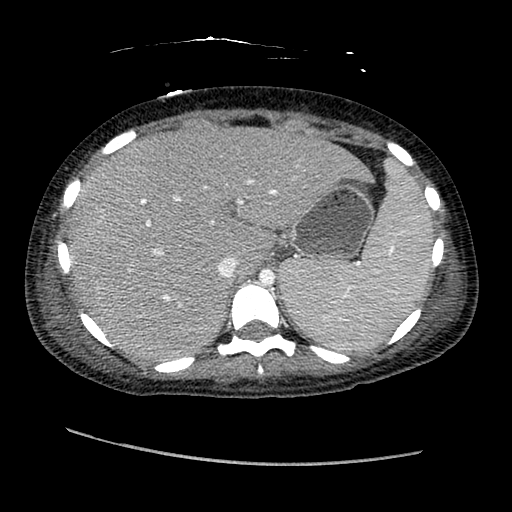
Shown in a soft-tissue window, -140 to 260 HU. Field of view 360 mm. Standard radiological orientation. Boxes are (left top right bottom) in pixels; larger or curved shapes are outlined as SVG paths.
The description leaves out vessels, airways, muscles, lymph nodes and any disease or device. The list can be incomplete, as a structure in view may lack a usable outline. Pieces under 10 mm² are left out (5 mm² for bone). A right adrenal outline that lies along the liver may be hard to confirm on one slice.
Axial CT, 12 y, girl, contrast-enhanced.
Outlined structures:
Liver at outline M201 126L260 127L328 141L356 157L367 167L373 179L370 183H334L300 212L276 239L262 262L235 289L223 324L209 344L193 354L171 359L137 357L118 346L98 326L80 297L69 253L72 216L86 180L109 156L152 134Z. Spinal canal at (244 320 268 341). Spleen: outline M386 158L394 159L407 170L429 209L432 222L429 269L416 302L382 344L363 351L334 349L312 339L293 322L282 301L280 270L287 260L293 258L347 263L359 259L385 196Z. Stomach: outline M340 185L350 186L360 192L372 208L371 220L358 251L353 255L341 257H320L302 252L293 242L292 236L296 224L318 199Z. The skeleton is at (58 243 70 272); (63 180 80 207); outline M81 314H85L90 317L103 332L105 338L112 345H106L95 337L84 325L81 319Z; outline M132 131L135 133V136L129 142L112 152H103V149L111 140L122 134Z; (155 357 193 372); outline M277 334L285 340L292 342L294 344L293 353L290 356L278 347L270 348L259 356H256L248 351H239L235 353L222 354L218 350L219 345H226L230 343L234 336L242 340H251L258 343Z; (231 284 278 329); outline M313 346L343 354L348 359L341 363L329 362L320 357L312 349Z; outline M388 144H395L402 148L410 156L412 163L410 165H406L400 161L390 151Z; outline M417 309L420 311V315L416 322L399 339L390 343L389 342L392 336L400 324L412 312Z; (424 187 440 209); (432 239 444 265). Outer skin contour at outline M219 86H279L347 98L400 123L431 149L459 194L471 232L479 280L473 317L463 336L453 346L422 365L342 391L253 399L134 395L116 391L75 373L43 346L28 316L24 270L38 206L59 166L93 130L119 112L171 89Z.